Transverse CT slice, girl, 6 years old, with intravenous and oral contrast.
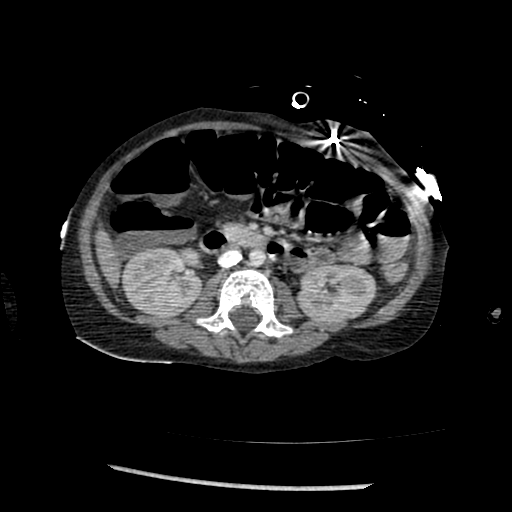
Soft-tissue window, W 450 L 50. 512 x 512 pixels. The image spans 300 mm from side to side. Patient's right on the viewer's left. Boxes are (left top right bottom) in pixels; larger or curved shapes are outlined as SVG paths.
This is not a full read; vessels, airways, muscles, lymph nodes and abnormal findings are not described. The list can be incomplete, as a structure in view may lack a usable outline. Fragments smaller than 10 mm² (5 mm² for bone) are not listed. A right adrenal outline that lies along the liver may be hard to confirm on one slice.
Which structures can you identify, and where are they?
- Liver: outline M99 222L103 225L109 235L111 245L119 264L117 284L114 288H112L107 282L98 258L95 242V227Z
- Large intestine: outline M197 127L213 128L220 133H266L306 144L366 168L386 179L388 185L345 204L314 199L297 190L280 191L273 183L250 199L239 200L211 192L190 162L189 191L171 211L196 221L195 237L176 246H145L121 259L114 245L116 234L108 227L116 200L108 186L111 178L149 144L173 134H186Z; (381 263 407 283)
- Right kidney: outline M150 248H166L175 252L190 248L199 257V265H188L180 271L173 270L169 273L173 281L184 277H196L201 281L197 297L176 315L161 317L138 309L128 300L124 291L122 274L126 264L135 254Z
- Duodenum: (199 228 230 253); (266 240 287 259)
- Pancreas: outline M229 222L241 224L254 232L266 236L267 239L263 248L257 246L245 247L230 239L222 230L223 226Z
- Small intestine: outline M272 186L281 194H298L309 201L344 207L352 206L370 194L385 191L402 204L411 217L407 249L391 261L367 264L324 262L294 271L285 262L291 246H334L342 243L348 234L310 235L247 216L248 204Z
- Left kidney: outline M336 264L357 266L368 272L376 283L375 294L366 309L359 315L342 322L321 323L305 314L298 304L301 280L311 268Z
- Bones: outline M243 270L256 271L267 279L272 289L274 316L280 324L291 329L290 333H284L278 337L255 331L262 320V315L251 304V301L246 298L239 304L234 305L227 313L233 329L225 327L215 332L198 323V319L209 318L218 310L221 290L225 281L231 274Z
- Skin surface: outline M198 108L263 112L294 121L315 120L356 128L374 138L400 168L431 185L435 194V215L447 244V258L435 316L414 343L376 359H326L295 369L243 373L182 362L129 361L91 347L76 334L64 304L60 281V235L70 209L94 171L127 140L171 116Z